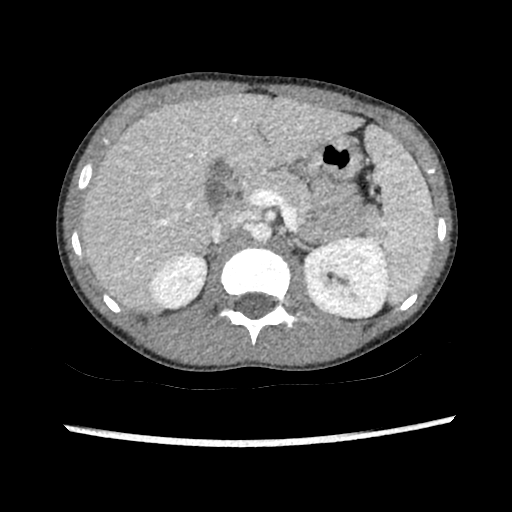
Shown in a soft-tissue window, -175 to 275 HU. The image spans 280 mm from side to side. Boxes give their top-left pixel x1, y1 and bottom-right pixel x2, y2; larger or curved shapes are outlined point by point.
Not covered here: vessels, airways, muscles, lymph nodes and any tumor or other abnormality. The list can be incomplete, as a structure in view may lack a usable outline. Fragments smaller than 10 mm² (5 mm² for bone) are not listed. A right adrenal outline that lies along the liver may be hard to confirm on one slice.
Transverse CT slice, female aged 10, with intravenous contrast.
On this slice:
Liver at outline [232, 94, 280, 97, 348, 114, 364, 122, 292, 160, 253, 171, 241, 172, 215, 156, 205, 170, 202, 183, 202, 195, 211, 220, 209, 242, 197, 251, 174, 253, 164, 258, 147, 282, 148, 298, 159, 311, 151, 314, 134, 311, 109, 295, 88, 260, 82, 212, 94, 178, 116, 140, 142, 115, 171, 104]; 81.0 cm². Right kidney: outline [183, 254, 197, 255, 205, 261, 206, 275, 203, 285, 197, 295, 184, 306, 176, 309, 159, 307, 150, 297, 149, 283, 159, 266, 166, 259]; 7.4 cm². Gallbladder: outline [216, 158, 221, 159, 231, 166, 233, 168, 234, 175, 227, 190, 226, 200, 219, 207, 212, 208, 207, 204, 204, 196, 204, 179, 208, 167]; 3.4 cm². The duodenum is at x1=231 y1=171 x2=248 y2=190. The spinal canal is at outline [249, 292, 260, 292, 267, 294, 273, 300, 273, 308, 260, 318, 248, 318, 238, 309, 237, 300, 242, 295]. Pancreas at outline [272, 170, 289, 172, 300, 177, 307, 183, 310, 194, 310, 203, 309, 209, 303, 221, 299, 221, 300, 215, 296, 205, 277, 190, 270, 187, 252, 187, 248, 185, 247, 179, 251, 175, 262, 171]; outline [373, 206, 375, 206, 379, 212, 380, 221, 385, 231, 385, 237, 383, 242, 381, 243, 376, 238, 369, 235, 366, 232, 367, 217]; 5.9 cm². Stomach at outline [342, 134, 348, 134, 354, 137, 361, 148, 363, 164, 356, 176, 350, 179, 337, 180, 323, 172, 315, 177, 307, 177, 299, 175, 291, 169, 291, 166, 301, 157]; 6.7 cm². Small intestine at outline [319, 178, 352, 183, 357, 187, 367, 208, 362, 231, 341, 235, 318, 244, 309, 243, 299, 236, 299, 231, 312, 208, 311, 182]; 9.7 cm². The left kidney is at outline [348, 235, 374, 239, 385, 259, 385, 300, 381, 308, 368, 317, 349, 318, 324, 311, 314, 305, 306, 287, 303, 265, 307, 254, 322, 244]; 17.4 cm². Spleen: outline [369, 124, 379, 126, 408, 150, 421, 172, 433, 209, 433, 244, 427, 267, 415, 288, 397, 305, 391, 305, 387, 300, 389, 274, 384, 250, 387, 233, 383, 223, 382, 188, 373, 177, 376, 165, 364, 142, 364, 131]; 22.0 cm². Bones at x1=71 y1=232 x2=81 y2=255; x1=78 y1=164 x2=91 y2=188; x1=103 y1=295 x2=120 y2=312; outline [279, 305, 289, 315, 295, 318, 291, 323, 291, 326, 288, 326, 288, 324, 285, 321, 278, 324, 266, 324, 258, 332, 254, 343, 252, 343, 249, 331, 244, 325, 234, 324, 226, 315, 220, 314, 225, 310, 231, 310, 234, 312, 238, 311, 246, 317, 255, 320, 273, 311]; outline [248, 248, 269, 250, 281, 257, 287, 264, 289, 283, 282, 300, 262, 291, 230, 294, 224, 288, 221, 275, 226, 262, 238, 252]; x1=400 y1=294 x2=416 y2=310; x1=437 y1=218 x2=445 y2=240. The skin surface is at outline [191, 72, 320, 80, 387, 102, 421, 125, 438, 148, 449, 174, 455, 200, 457, 237, 451, 266, 439, 291, 410, 326, 358, 357, 321, 369, 285, 371, 241, 367, 189, 371, 163, 365, 138, 353, 109, 332, 89, 312, 68, 280, 58, 250, 58, 201, 68, 166, 91, 127, 123, 94, 152, 80].